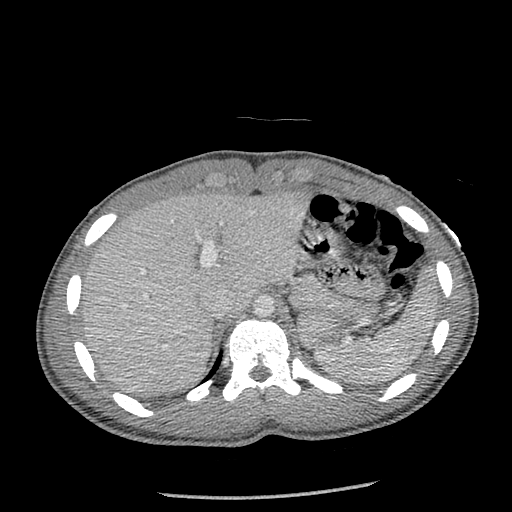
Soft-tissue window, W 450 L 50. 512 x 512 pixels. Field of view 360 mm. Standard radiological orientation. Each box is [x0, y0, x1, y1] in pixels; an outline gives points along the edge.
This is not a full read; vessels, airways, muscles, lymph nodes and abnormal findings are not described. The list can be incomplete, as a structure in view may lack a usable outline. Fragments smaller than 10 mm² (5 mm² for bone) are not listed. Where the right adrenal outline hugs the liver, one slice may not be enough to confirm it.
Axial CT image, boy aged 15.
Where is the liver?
Outline 296,191 307,192 310,196 297,232 292,274 284,281 264,283 245,306 216,321 201,375 181,389 151,394 125,391 110,382 88,347 82,311 88,268 109,231 140,208 165,198.
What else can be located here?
- Vertebral canal: outline 257,366 264,366 268,368 270,371 269,376 262,380 256,380 252,378 250,376 250,371 251,369
- Spleen: outline 425,265 431,266 435,276 435,316 423,350 409,367 385,382 359,384 341,379 319,365 312,354 315,344 364,338 397,319 404,311
- Stomach: outline 303,310 325,310 331,312 339,316 344,321 345,328 341,334 335,337 321,340 306,339 302,337 296,329 296,318; outline 306,227 320,227 336,234 340,239 343,248 340,256 332,261 315,267 301,265 298,257 298,244 300,234
- Pancreas: outline 304,276 312,277 325,287 353,300 373,303 377,306 377,311 368,318 350,319 323,308 294,307 288,302 288,292 290,286 297,279
- Small bowel: outline 345,254 369,262 377,268 385,282 385,294 381,298 370,300 343,293 319,280 313,273 315,270 334,262
- Large bowel: outline 319,192 381,205 398,216 417,235 423,243 425,255 414,281 406,289 391,290 384,273 376,264 351,253 339,232 310,219 308,205 311,197
- Bone: outline 73,276 77,276 80,279 81,289 77,306 73,311 70,312 68,310 66,302 66,292 68,283; outline 77,342 82,343 87,348 91,356 94,368 93,379 91,379 86,374 78,361 74,350 74,345; outline 107,214 112,214 115,217 114,221 97,239 87,244 85,240 86,234 89,229 97,219; outline 116,393 124,394 133,398 145,409 150,411 151,415 141,417 127,411 120,406 114,399 114,394; outline 208,381 210,383 208,386 207,394 204,397 198,401 192,401 188,398 188,394 193,389; outline 246,320 276,324 283,331 287,342 287,363 290,366 297,358 314,373 338,384 341,391 329,393 317,388 309,380 298,377 294,381 299,387 296,395 273,384 262,389 257,386 247,387 234,399 225,399 223,391 230,380 233,367 228,345 230,336 237,325 with a hole 259,354 271,372 271,375 260,383 248,375 257,363; outline 408,374 413,374 415,376 415,380 407,389 389,399 384,401 381,400 387,389 395,381; outline 401,206 410,208 416,212 424,220 427,229 425,231 420,231 405,221 400,216 397,210; outline 443,320 447,322 448,331 441,349 438,352 435,352 432,344 432,336 438,323; outline 439,262 444,263 451,274 452,286 451,291 448,295 446,295 442,289 436,273 436,266
- Body surface (skin): outline 217,150 302,150 356,164 406,189 453,232 475,281 479,302 477,326 465,357 427,403 395,423 346,437 309,440 270,435 239,447 204,447 154,445 120,437 88,420 56,392 38,356 36,319 44,286 69,236 94,206 120,186 174,162